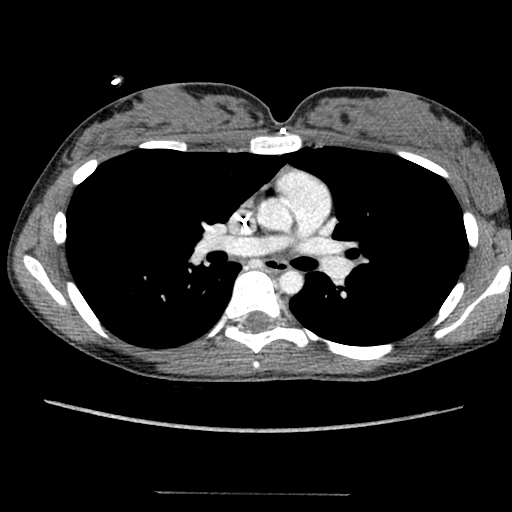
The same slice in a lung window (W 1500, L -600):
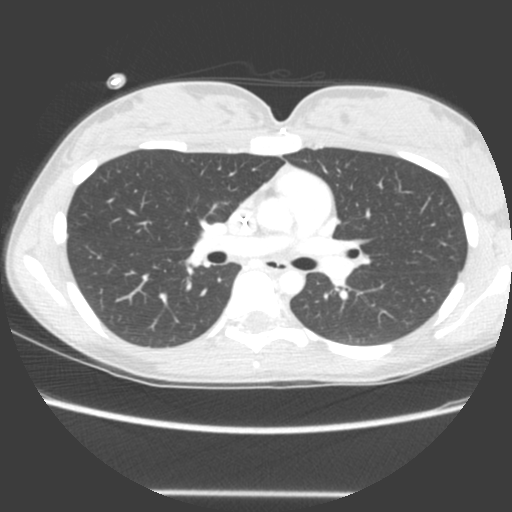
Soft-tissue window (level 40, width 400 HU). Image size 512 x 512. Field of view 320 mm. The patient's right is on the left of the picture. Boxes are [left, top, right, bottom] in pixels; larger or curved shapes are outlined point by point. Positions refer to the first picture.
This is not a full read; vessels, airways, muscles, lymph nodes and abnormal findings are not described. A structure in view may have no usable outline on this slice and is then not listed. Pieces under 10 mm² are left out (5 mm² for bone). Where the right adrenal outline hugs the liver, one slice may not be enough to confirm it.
Axial CT image, 16 y, girl, IV and oral contrast given.
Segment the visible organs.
- Right breast: outline 200,82 226,84 248,92 267,108 269,123 257,130 170,132 119,138 98,146 74,163 65,164 60,159 60,150 70,134 102,108 144,90
- Right lung: outline 135,150 244,152 271,158 270,178 224,221 199,221 199,238 185,261 187,272 191,274 194,271 192,267 208,268 212,264 208,259 211,252 222,252 225,264 234,262 240,269 215,322 194,339 172,347 137,345 111,331 82,294 66,252 66,215 76,189 101,164
- Spinal canal: outline 252,311 260,311 266,314 269,321 266,328 261,331 252,331 246,327 244,324 244,319 248,313
- Esophagus: outline 265,258 276,258 284,260 289,267 285,271 269,270 265,268 263,265 263,259
- Left lung: outline 303,148 346,148 396,156 436,174 449,187 461,211 467,256 437,310 406,335 374,345 341,343 309,329 292,312 290,301 304,287 309,272 324,274 345,300 347,289 350,289 346,284 347,278 355,268 370,262 360,248 362,239 333,237 340,220 328,184 314,173 286,160 286,154; [293, 258, 316, 269]; [347, 249, 359, 257]
- Left breast: outline 338,87 378,88 415,94 442,105 467,121 484,138 499,164 505,187 502,212 495,217 482,215 460,173 436,153 410,145 304,127 294,121 294,112 305,99 319,91
- Bones: outline 25,256 29,256 35,259 40,264 50,283 63,297 65,304 60,304 55,300 40,281 30,272 24,262; outline 59,212 61,212 65,218 65,238 61,242 57,242 53,235 54,219; outline 68,283 71,283 75,286 97,319 100,328 106,336 101,335 94,330 80,315 69,296 67,289; outline 90,160 96,161 96,165 93,171 79,183 74,183 72,179 75,171; outline 149,141 172,141 180,144 183,143 185,145 185,149 183,150 171,147 140,146 141,144; outline 224,317 225,318 221,327 211,336 210,333; outline 229,327 234,327 244,333 252,334 258,334 261,332 269,331 276,327 293,328 301,330 304,333 306,332 306,330 308,330 314,334 317,337 317,339 311,339 306,334 305,337 307,339 307,342 304,345 299,346 295,342 288,339 278,338 268,342 257,352 255,352 245,344 228,337 225,334 225,331; outline 250,271 262,272 273,284 271,294 273,296 274,294 276,295 276,301 279,306 279,313 275,317 272,317 261,310 249,311 239,316 239,319 228,317 226,309 232,299 236,281 242,274; outline 286,135 295,135 299,138 300,145 297,149 282,153 257,153 251,149 251,141 253,139 259,137 282,137; outline 327,341 347,346 358,347 388,345 390,346 390,349 378,358 360,360 333,352 330,349 330,346; outline 400,152 407,152 425,158 441,167 446,172 447,175 441,175 418,163 407,159 403,157 399,153; outline 503,266 507,266 509,268 508,282 505,289 500,293 490,294 482,298 472,308 465,319 459,325 442,336 437,337 435,334 439,330 446,328 456,322 461,317 468,306 472,304 489,287 497,273; outline 459,283 463,285 463,292 461,297 453,309 441,321 436,323 442,305 452,290; outline 466,213 469,213 473,216 478,228 478,239 477,243 474,246 468,241 466,228 464,225 464,215
- Skin surface: outline 176,82 218,82 236,86 252,94 279,118 288,116 307,97 320,90 336,86 371,86 424,96 467,120 485,138 500,164 506,187 505,203 510,213 510,298 495,339 488,346 457,359 372,383 312,380 180,382 142,377 102,363 46,327 19,299 7,272 10,237 28,194 57,149 89,116 126,94